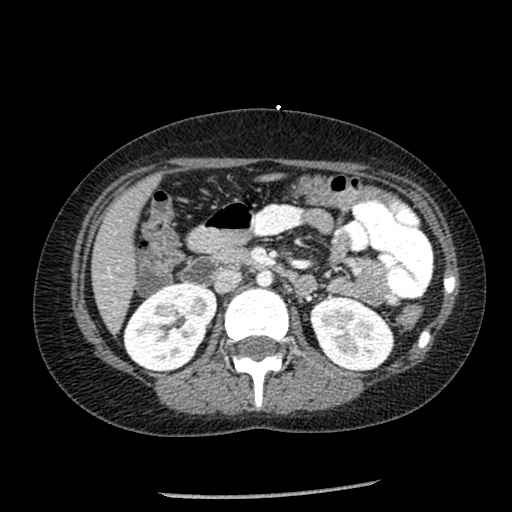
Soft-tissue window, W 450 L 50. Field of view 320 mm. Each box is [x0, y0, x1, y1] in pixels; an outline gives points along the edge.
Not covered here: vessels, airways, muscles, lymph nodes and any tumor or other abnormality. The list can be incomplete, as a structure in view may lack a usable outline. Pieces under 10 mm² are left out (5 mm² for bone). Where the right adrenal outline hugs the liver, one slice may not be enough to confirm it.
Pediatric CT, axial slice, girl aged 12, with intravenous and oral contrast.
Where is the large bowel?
Outline 160,189 165,190 171,196 175,213 171,224 179,235 178,246 185,253 185,258 174,270 171,283 143,298 134,290 137,267 135,243 140,234 141,223 149,214 150,197; outline 314,172 327,176 342,174 351,177 356,175 364,183 386,188 397,195 387,201 378,199 361,200 344,209 333,209 306,203 292,192 292,186 301,176; [396, 302, 424, 331].
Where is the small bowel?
Outline 396,197 418,214 421,231 434,252 433,273 426,291 419,298 404,299 396,306 367,303 352,296 329,292 327,286 330,281 351,274 341,264 328,264 332,240 317,233 310,225 254,236 240,245 212,253 197,253 184,242 184,235 192,226 232,199 243,201 255,212 273,202 345,211 360,202 374,200 386,203; [292, 275, 317, 297].
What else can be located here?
- Liver: outline 157,172 163,173 141,207 133,229 133,285 123,321 114,335 100,315 92,289 91,264 96,235 115,198 131,185; [254, 172, 283, 181]
- Right kidney: outline 175,283 210,289 215,296 216,311 206,326 195,354 185,364 168,371 146,369 128,355 123,342 124,328 142,302
- Duodenum: outline 200,256 209,256 214,259 222,261 237,260 239,262 239,267 223,267 209,285 203,285 190,281 181,280 178,276 179,273 192,259; outline 276,264 281,264 284,267 297,272 297,278 292,282 274,272 270,268 270,266
- Pancreas: [212, 246, 250, 260]
- Vertebral canal: [235, 335, 280, 361]
- Left kidney: outline 333,297 355,300 378,313 386,322 393,334 393,347 379,366 364,371 348,370 334,364 325,355 313,331 310,313 318,302
- Bone: outline 248,290 264,290 279,297 285,306 288,316 287,330 283,336 285,340 277,340 267,335 249,335 238,340 230,340 231,338 227,334 225,326 225,314 232,300; outline 268,356 280,356 281,367 275,371 268,370 264,374 262,384 262,400 261,404 257,406 254,396 253,378 247,372 239,372 235,368 233,360 234,357 237,359 248,357 254,361 259,362; [419, 332, 429, 347]; [444, 277, 454, 292]
- Body surface (skin): outline 242,108 307,112 371,130 424,163 467,214 479,240 485,267 485,305 481,324 459,370 434,397 415,411 385,423 331,433 251,429 198,437 162,437 129,431 92,415 68,396 46,367 33,325 34,281 46,237 75,188 110,154 147,132 181,119